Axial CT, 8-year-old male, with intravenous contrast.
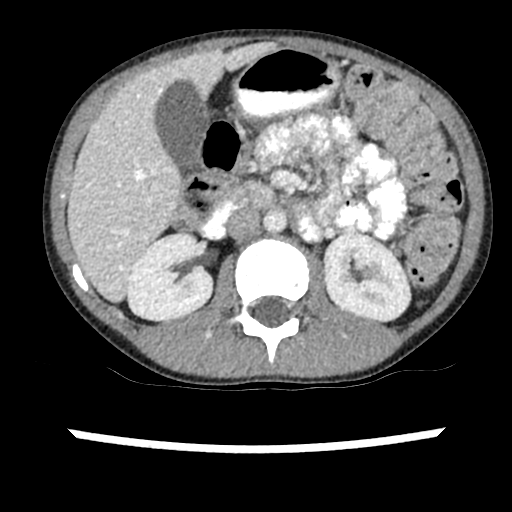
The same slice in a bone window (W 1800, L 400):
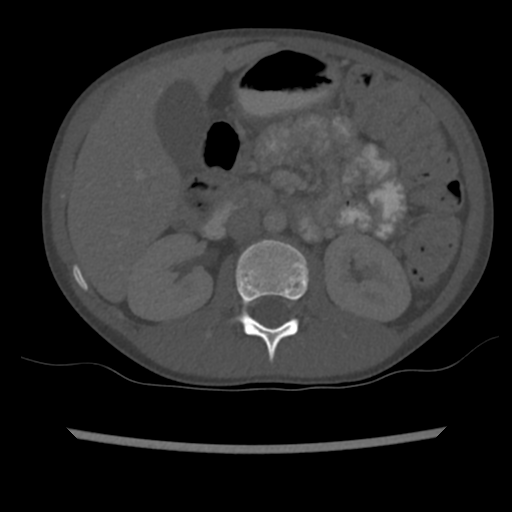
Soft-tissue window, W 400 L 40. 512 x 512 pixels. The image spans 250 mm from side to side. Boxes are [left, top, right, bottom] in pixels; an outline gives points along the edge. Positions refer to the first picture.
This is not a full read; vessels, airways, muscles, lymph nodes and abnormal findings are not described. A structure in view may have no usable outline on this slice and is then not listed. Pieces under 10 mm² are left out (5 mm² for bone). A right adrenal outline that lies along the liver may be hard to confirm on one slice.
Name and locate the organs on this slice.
- Liver: outline 259,42 277,45 240,67 224,68 205,97 188,75 172,78 157,95 152,110 155,133 180,178 175,215 132,263 123,299 119,302 108,300 82,268 68,228 69,197 76,165 93,125 110,100 142,73 194,54 214,50 227,54
- Right kidney: outline 177,233 193,236 197,240 196,251 194,256 172,263 168,270 177,271 177,279 184,278 193,271 205,271 213,282 212,293 200,308 181,317 168,320 142,318 128,304 127,288 132,268 151,245
- Gallbladder: outline 180,78 189,78 195,84 206,113 205,132 195,162 189,167 180,165 172,159 158,135 155,124 155,109 163,90 169,83
- Large intestine: outline 213,119 228,120 236,129 241,140 245,174 205,210 195,229 177,230 173,223 181,187 190,169 198,160 208,124; outline 357,63 380,68 415,91 439,121 457,162 459,179 464,187 464,202 458,213 459,241 451,263 431,287 419,289 412,284 405,270 402,244 412,227 432,212 414,202 402,177 397,156 358,128 343,97 345,77
- Duodenum: outline 239,184 245,186 248,191 248,206 235,211 228,218 226,223 226,234 224,238 205,238 198,230 198,225 202,217 220,197 232,187; outline 281,194 301,198 307,202 314,220 323,230 323,238 319,243 308,243 293,231 289,224 286,211 278,201 278,198
- Stomach: outline 285,47 312,52 331,61 341,72 338,98 327,105 259,121 245,118 236,109 232,98 237,80 255,60
- Pancreas: [244, 180, 276, 209]
- Small intestine: outline 330,107 343,110 359,134 388,150 397,163 407,193 408,215 402,231 393,239 384,240 361,230 338,233 335,227 320,224 309,198 321,188 323,180 311,162 279,164 260,172 257,161 245,158 244,144 263,129 293,116 with a hole 359,184 365,184 370,190 363,199 356,200 352,195
- Spinal canal: [253, 297, 287, 327]
- Left kidney: outline 349,233 362,233 376,239 392,253 403,269 411,300 395,319 384,322 356,315 339,307 328,295 324,281 324,253 334,239
- Bones: [73, 264, 88, 290]; outline 264,239 278,240 296,248 305,258 309,278 307,289 296,300 281,295 263,295 245,307 252,318 269,328 280,326 291,318 297,319 298,330 278,342 272,361 269,360 265,342 259,336 246,334 242,323 235,319 244,307 236,287 238,259 247,247
- Skin surface: outline 247,28 326,33 393,56 429,77 456,101 481,145 492,202 491,242 483,271 466,300 442,327 399,362 369,377 339,383 237,385 198,385 163,377 117,349 79,314 59,286 48,261 42,222 46,170 60,127 78,98 105,73 150,48 196,34